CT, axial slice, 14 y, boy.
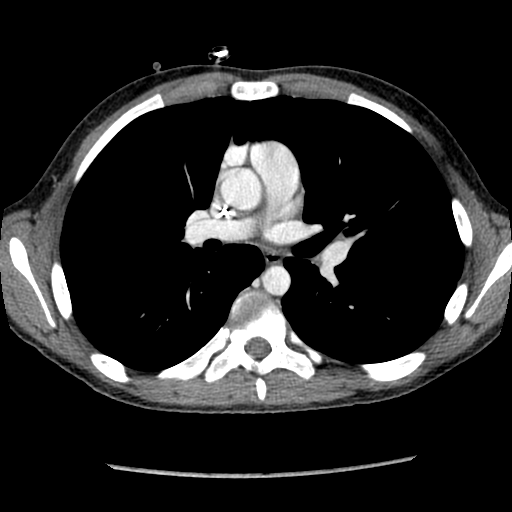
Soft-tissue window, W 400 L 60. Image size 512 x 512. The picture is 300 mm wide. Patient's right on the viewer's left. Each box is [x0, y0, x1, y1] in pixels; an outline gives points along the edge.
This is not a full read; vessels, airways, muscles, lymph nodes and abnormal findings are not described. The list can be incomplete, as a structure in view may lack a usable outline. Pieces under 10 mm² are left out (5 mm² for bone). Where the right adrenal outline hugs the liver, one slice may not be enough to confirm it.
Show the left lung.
Outline 280,96 333,100 378,114 405,131 421,147 443,181 463,248 461,272 433,332 398,357 368,363 333,357 302,339 284,313 282,299 292,285 292,276 284,261 296,258 294,249 326,228 321,223 309,223 304,219 306,188 294,152 278,139 246,137 246,104 with a hole 400,196 402,197 401,201 386,213 385,211 with a hole 346,211 357,215 350,221 349,232 354,233 363,227 370,229 351,248 348,258 335,268 341,283 333,289 317,269 302,258 316,253 343,226 340,220.
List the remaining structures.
- Right lung: outline 223,96 237,102 233,110 232,135 219,163 209,204 203,209 194,209 187,216 180,241 193,250 202,248 207,240 217,240 223,246 254,246 263,257 263,268 237,293 223,323 196,351 162,369 136,369 101,351 76,320 60,254 66,211 76,188 97,156 131,122 169,106 with a hole 184,159 188,162 194,186 193,200 181,167 with a hole 188,285 192,290 190,311 184,297
- Heart: outline 267,141 278,142 288,149 301,177 301,220 295,238 285,247 232,237 221,229 211,212 216,179 228,146 231,143 243,145
- Spinal canal: [244, 337, 271, 361]
- Esophagus: [263, 249, 282, 265]
- Bones: outline 14,237 17,238 25,248 30,271 46,303 49,314 54,323 53,326 47,320 41,303 31,284 25,276 15,267 11,260 9,252 9,242; [51, 265, 71, 317]; outline 157,94 160,96 163,105 160,107 150,109 136,116 125,124 104,145 83,172 77,177 77,172 82,161 91,148 109,127 126,112; outline 96,354 107,356 121,364 123,372 127,379 125,381 117,381 101,372 92,361 92,356; outline 269,309 276,310 284,319 285,345 310,361 313,373 308,378 285,367 275,367 269,371 260,370 258,366 272,348 265,338 258,335 248,339 243,347 253,360 249,368 239,363 220,378 213,381 206,380 206,372 212,362 231,342 228,337 223,347 216,350 209,357 205,367 193,377 183,379 160,376 163,371 192,357 221,328 227,328 230,333 244,329; [232, 82, 277, 99]; [233, 298, 241, 309]; [256, 379, 266, 399]; [291, 333, 299, 342]; [309, 350, 319, 361]; outline 351,94 355,94 386,108 403,120 409,127 409,130 405,129 373,109 363,105 348,102; outline 414,353 423,355 424,357 421,362 411,372 394,380 377,380 372,377 370,371 365,366 367,364 388,362; outline 462,285 466,288 465,300 458,316 454,321 450,323 445,315 446,306 455,291; outline 455,200 464,209 471,226 472,235 471,242 469,244 465,243 462,240 458,231 452,207 452,203; outline 508,244 510,244 511,249 511,260 509,269 486,290 479,300 473,313 467,317 467,311 477,299 498,257
- Skin surface: outline 201,62 209,65 231,62 250,69 301,65 348,68 385,80 423,103 450,131 484,184 510,215 510,300 492,341 426,385 385,401 281,413 180,413 145,409 107,397 21,339 12,328 1,299 1,215 35,184 71,131 103,99 154,69